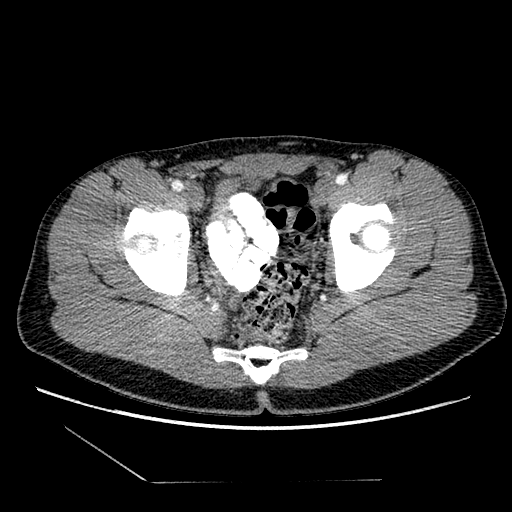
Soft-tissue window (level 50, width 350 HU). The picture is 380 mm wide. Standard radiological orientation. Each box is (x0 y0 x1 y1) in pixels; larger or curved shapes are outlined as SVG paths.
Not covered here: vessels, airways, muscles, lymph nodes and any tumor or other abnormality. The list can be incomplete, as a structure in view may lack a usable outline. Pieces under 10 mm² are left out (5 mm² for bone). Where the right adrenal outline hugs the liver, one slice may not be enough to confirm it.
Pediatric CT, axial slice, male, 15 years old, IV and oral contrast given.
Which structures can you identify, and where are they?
- Small intestine: outline M242 192L257 199L266 220L277 232L278 242L274 251L260 265L256 282L247 291L238 294L214 267L208 252L206 230L216 212Z
- Large intestine: outline M285 176L306 182L318 222L313 266L301 313L285 344L236 342L231 327L240 303L258 284L261 267L280 245V235L261 205V193L271 182Z
- Urinary bladder: outline M232 175H236L239 178L237 191L216 206L214 199L217 186L222 180Z
- Left femoral head: outline M370 226H381L387 233V242L381 249H371L364 242L363 233L366 228Z
- Other bones: outline M135 208L150 213L174 210L183 214L187 220L189 243L186 281L182 292L178 295H169L148 287L126 259L124 252L126 249L142 252L157 242V238L147 232L124 238V229L130 213Z; outline M253 346L272 348L280 353L303 349L307 356L304 359H289L282 362L277 371L262 383H257L254 381L237 362L230 360L217 361L214 358V350L216 348H221L227 351L228 356L243 359L245 356L242 353L236 352Z with a hole M252 357L268 358L270 362L266 366L256 368L250 362Z; outline M350 202L366 206L384 204L388 208L392 216L391 221L382 219L368 221L357 231L352 232L349 239L362 249L369 248L377 251L385 246L393 252V257L371 283L346 292L336 282L330 223L337 211Z
- Skin surface: outline M243 136H309L340 142L382 144L422 158L451 174L467 190L477 208L491 258L505 292V310L495 337L441 375L391 399L341 413L289 419L271 415L229 419L163 409L99 387L40 357L25 345L18 332L16 316L34 241L47 209L68 185L96 166L123 154Z